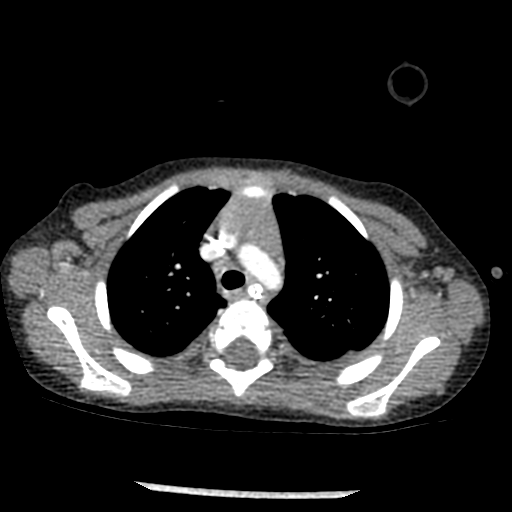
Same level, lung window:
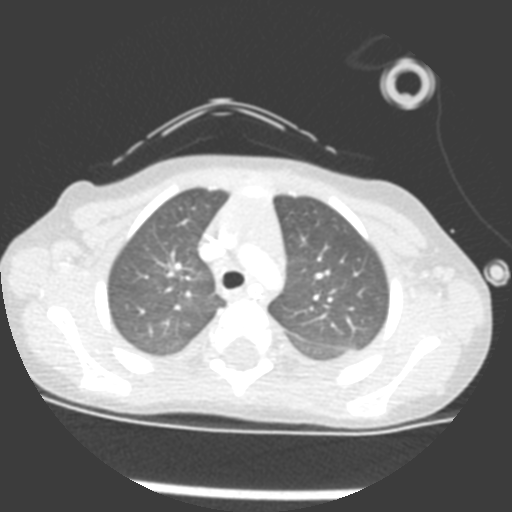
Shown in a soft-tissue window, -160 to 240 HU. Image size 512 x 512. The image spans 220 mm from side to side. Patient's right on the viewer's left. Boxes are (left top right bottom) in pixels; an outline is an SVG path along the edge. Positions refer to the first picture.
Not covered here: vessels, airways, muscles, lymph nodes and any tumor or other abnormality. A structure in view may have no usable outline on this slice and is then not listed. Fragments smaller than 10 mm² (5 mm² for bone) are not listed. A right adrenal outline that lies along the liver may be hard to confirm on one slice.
Transverse CT slice, boy aged 3, IV contrast given.
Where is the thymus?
Outline M236 196H261L270 202L282 248L280 255L270 253L255 239L244 233L211 228L223 208Z.
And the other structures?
Right lung: outline M191 188L222 190L228 194L197 243V253L209 268L215 293L224 303L179 350L164 355L148 353L127 340L114 324L108 302V277L116 257L137 230L166 201Z with a hole M172 259L179 261L182 269L170 278L166 275L169 270L167 264Z
Spinal canal: (225 339 255 368)
Esophagus: (244 279 266 300)
Left lung: outline M280 194L309 196L323 202L341 215L377 253L387 280V314L379 331L363 347H349L329 359H314L292 343L286 330L269 313L268 305L286 282V253L273 201Z
Bones: outline M51 307H62L68 311L74 321L83 348L101 367L129 384L130 390L127 394L125 395L105 389L94 390L82 386L81 382L84 377V372L81 362L63 332L47 316V312Z; (95 282 109 329); outline M115 348L133 353L147 360L152 369L145 373H136L131 371L116 357L114 353Z; outline M172 186H175L177 190L161 202L129 235V231L139 214L154 199Z; (210 300 270 352); outline M215 359L221 360L226 368L241 372L253 369L263 359L268 360L272 367L250 383L240 395H237L234 392L232 385L224 377H222L219 373L210 367L211 361Z; (243 186 265 196); outline M332 197L342 203L355 215L361 222L366 232V236H364L343 214L329 202L330 198Z; outline M376 355L381 357L380 361L373 370L366 376L349 384H341L338 382L337 379L343 370L347 367Z; outline M431 336L436 337L440 342L439 344L424 354L412 366L388 397L385 404V409L382 413L377 415H354L348 410L347 405L349 402L375 392L389 384L402 371L412 352L420 341Z; outline M394 280L397 281L401 288L402 308L395 329L385 339L384 335L390 309L391 285Z
Skin surface: outline M202 156L298 162L352 178L389 184L416 200L479 272L487 288L489 338L479 366L463 388L440 408L416 419L377 427L342 428L260 422L192 412H118L72 401L41 385L22 358L1 303V254L76 186L110 184L167 161Z